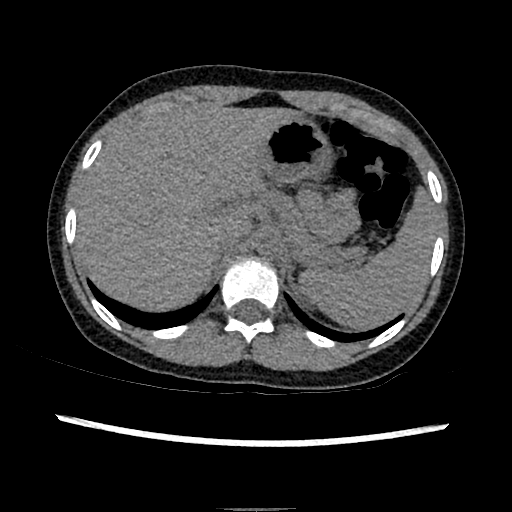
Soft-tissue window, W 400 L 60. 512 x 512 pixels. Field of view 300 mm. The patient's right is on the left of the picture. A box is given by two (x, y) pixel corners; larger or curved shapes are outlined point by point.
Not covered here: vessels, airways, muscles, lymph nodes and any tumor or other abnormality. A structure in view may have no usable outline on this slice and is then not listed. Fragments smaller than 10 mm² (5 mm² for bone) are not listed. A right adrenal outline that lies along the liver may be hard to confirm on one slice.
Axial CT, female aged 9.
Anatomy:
| Structure | Location |
|---|---|
| Spinal canal | outline (246, 298) (255, 298) (263, 304) (263, 316) (255, 322) (246, 322) (242, 320) (236, 312) (236, 308) (239, 302) |
| Right lung | outline (92, 286) (94, 286) (104, 296) (124, 306) (140, 312) (146, 312) (148, 314) (165, 314) (167, 312) (175, 312) (203, 300) (208, 295) (211, 296) (209, 302) (194, 317) (184, 323) (172, 325) (170, 327) (162, 327) (159, 329) (149, 329) (141, 325) (129, 323) (115, 315) (96, 298) (93, 293) |
| Left lung | outline (290, 302) (292, 302) (310, 320) (316, 322) (324, 328) (328, 328) (336, 332) (341, 332) (343, 334) (361, 334) (382, 327) (384, 328) (377, 334) (366, 337) (364, 339) (356, 339) (354, 341) (339, 341) (337, 339) (332, 339) (321, 333) (313, 331) (298, 318) (293, 311) |
| Liver | outline (194, 106) (280, 107) (304, 115) (272, 126) (263, 137) (257, 158) (265, 187) (254, 196) (256, 206) (251, 228) (216, 257) (200, 294) (174, 309) (137, 307) (102, 290) (84, 267) (77, 235) (82, 191) (98, 155) (122, 128) (152, 114) |
| Spleen | outline (419, 185) (425, 190) (432, 209) (432, 243) (423, 277) (406, 305) (388, 320) (363, 329) (348, 327) (321, 311) (301, 290) (301, 273) (314, 268) (347, 272) (365, 267) (395, 240) |
| Stomach | outline (291, 120) (313, 122) (321, 129) (329, 143) (333, 161) (328, 173) (318, 181) (305, 178) (283, 183) (272, 179) (262, 167) (259, 154) (264, 139) (274, 127) |
| Pancreas | outline (266, 191) (277, 191) (290, 197) (299, 210) (306, 231) (318, 242) (336, 247) (365, 246) (368, 251) (361, 265) (356, 269) (341, 270) (301, 264) (290, 250) (284, 230) (274, 209) (267, 203) (259, 201) (256, 197) |
| Small intestine | outline (303, 182) (329, 184) (337, 188) (352, 188) (355, 191) (355, 208) (360, 224) (345, 241) (325, 243) (308, 229) (295, 198) (296, 191) |
| Large intestine | outline (333, 119) (345, 120) (359, 132) (388, 142) (407, 154) (407, 174) (411, 188) (399, 221) (391, 229) (384, 230) (374, 222) (361, 219) (357, 209) (359, 192) (338, 175) (336, 160) (341, 153) (320, 125) |
| Right adrenal gland | (206, 264)-(217, 288) |
| Left adrenal gland | outline (288, 271) (299, 291) (311, 304) (312, 309) (306, 307) (294, 294) (288, 281) |
| Skeleton | outline (70, 210) (73, 210) (75, 213) (76, 220) (76, 229) (74, 237) (71, 242) (68, 241) (65, 232) (66, 217); (83, 141)-(100, 168); outline (92, 300) (95, 300) (103, 306) (114, 317) (120, 327) (119, 329) (111, 326) (101, 318) (95, 310) (92, 304); (154, 326)-(186, 338); outline (248, 260) (259, 262) (261, 265) (270, 269) (275, 275) (277, 296) (271, 307) (268, 307) (254, 297) (244, 297) (229, 307) (224, 301) (222, 289) (225, 276) (232, 267); outline (230, 319) (240, 321) (248, 326) (258, 322) (264, 322) (268, 319) (273, 329) (270, 332) (259, 331) (248, 341) (239, 330) (228, 331) (225, 329); (306, 332)-(333, 347); outline (401, 321) (403, 321) (403, 325) (398, 332) (384, 342) (371, 347) (370, 346) (370, 344) (379, 335); (427, 172)-(441, 202); outline (438, 238) (440, 238) (443, 243) (443, 253) (437, 270) (434, 274) (432, 274) (431, 259) (434, 245) |
| Outer skin contour | outline (208, 64) (316, 72) (371, 86) (399, 102) (420, 123) (443, 155) (457, 184) (463, 210) (465, 236) (459, 277) (430, 337) (392, 373) (363, 385) (331, 392) (199, 383) (146, 371) (104, 351) (80, 331) (70, 316) (54, 279) (46, 237) (50, 197) (62, 162) (85, 128) (128, 87) (154, 74) |